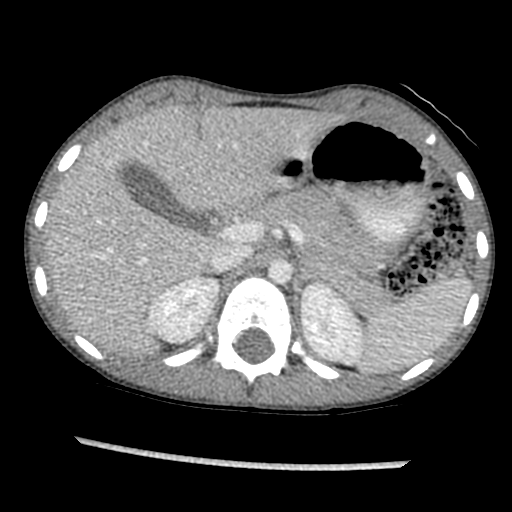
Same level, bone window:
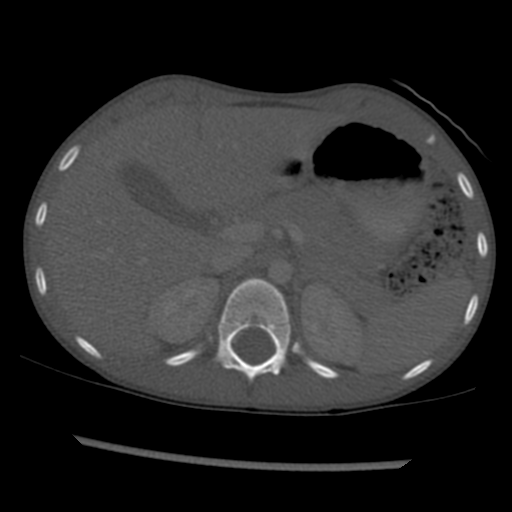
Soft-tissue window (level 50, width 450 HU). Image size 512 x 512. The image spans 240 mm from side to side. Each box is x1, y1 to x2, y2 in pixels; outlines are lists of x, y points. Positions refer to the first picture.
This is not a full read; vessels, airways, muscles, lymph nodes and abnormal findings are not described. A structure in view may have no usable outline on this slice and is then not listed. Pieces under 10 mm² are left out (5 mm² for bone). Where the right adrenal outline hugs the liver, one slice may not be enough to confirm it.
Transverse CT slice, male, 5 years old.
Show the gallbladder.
Outline [128, 164, 137, 164, 152, 172, 184, 207, 205, 213, 209, 218, 209, 225, 205, 229, 184, 227, 146, 209, 134, 197, 121, 176, 122, 168]; 5.4 cm².
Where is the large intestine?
Outline [430, 156, 451, 173, 469, 211, 473, 234, 472, 267, 467, 272, 447, 273, 413, 295, 395, 300, 383, 283, 381, 271, 386, 260, 418, 232, 426, 217, 432, 193]; 14.7 cm².
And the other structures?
Spinal canal: x1=233 y1=328 x2=274 y2=363
Liver: outline [170, 105, 331, 111, 342, 113, 344, 118, 328, 127, 305, 156, 284, 156, 278, 160, 275, 189, 219, 211, 184, 204, 157, 173, 140, 162, 128, 161, 120, 166, 118, 176, 140, 207, 163, 220, 205, 236, 210, 248, 201, 273, 173, 282, 150, 304, 146, 325, 159, 340, 161, 350, 149, 356, 119, 355, 88, 338, 62, 309, 46, 262, 49, 217, 66, 178, 91, 144, 141, 112]; 79.4 cm²
Spleen: outline [452, 274, 464, 276, 470, 287, 463, 310, 446, 338, 428, 354, 405, 367, 374, 374, 362, 371, 359, 366, 366, 345, 367, 320, 378, 311, 408, 300]; 14.0 cm²
Stomach: outline [351, 120, 396, 132, 416, 143, 425, 154, 430, 172, 427, 207, 417, 227, 401, 241, 389, 243, 376, 237, 361, 226, 338, 199, 314, 183, 305, 181, 299, 185, 287, 185, 278, 176, 284, 160, 306, 158, 330, 129]; 24.7 cm²
Pancreas: outline [306, 186, 330, 196, 368, 236, 392, 246, 376, 272, 384, 293, 392, 303, 364, 317, 335, 289, 308, 274, 304, 265, 306, 240, 297, 223, 272, 226, 249, 219, 251, 210, 257, 205]; 18.5 cm²
Right kidney: outline [201, 275, 218, 278, 220, 292, 215, 307, 200, 332, 191, 339, 180, 343, 169, 342, 155, 335, 150, 327, 150, 313, 160, 294, 182, 280]; 7.7 cm²
Left kidney: outline [313, 283, 321, 284, 339, 295, 353, 310, 361, 324, 363, 347, 360, 356, 352, 363, 335, 362, 321, 357, 308, 343, 302, 331, 301, 297, 304, 290]; 8.4 cm²
Bones: x1=34 y1=202 x2=48 y2=227; x1=35 y1=267 x2=47 y2=295; x1=58 y1=145 x2=80 y2=171; x1=75 y1=335 x2=102 y2=358; x1=164 y1=344 x2=201 y2=366; x1=205 y1=331 x2=211 y2=342; outline [246, 279, 262, 280, 281, 294, 287, 306, 291, 330, 285, 364, 279, 373, 260, 374, 252, 381, 242, 372, 232, 368, 226, 369, 214, 359, 218, 350, 217, 326, 224, 306, 232, 290] with a hole [251, 324, 266, 331, 275, 348, 274, 352, 259, 364, 244, 361, 231, 347, 233, 337]; outline [296, 341, 300, 343, 300, 347, 306, 356, 333, 369, 338, 373, 338, 376, 335, 378, 328, 379, 321, 377, 313, 371, 305, 362, 303, 355, 292, 351, 291, 348, 294, 342]; x1=402 y1=358 x2=433 y2=380; x1=426 y1=134 x2=435 y2=143; x1=456 y1=172 x2=474 y2=199; x1=463 y1=294 x2=478 y2=325; x1=476 y1=231 x2=488 y2=257
Skin surface: outline [168, 75, 191, 76, 247, 90, 278, 93, 343, 84, 370, 85, 408, 99, 437, 121, 455, 143, 479, 184, 491, 219, 495, 252, 489, 295, 479, 323, 462, 351, 444, 370, 409, 393, 366, 407, 311, 415, 253, 409, 210, 409, 171, 403, 116, 384, 82, 363, 55, 338, 36, 309, 24, 261, 24, 227, 34, 190, 59, 147, 91, 115, 130, 88]